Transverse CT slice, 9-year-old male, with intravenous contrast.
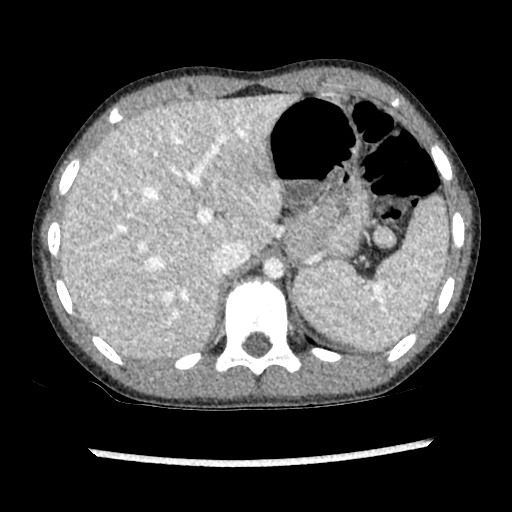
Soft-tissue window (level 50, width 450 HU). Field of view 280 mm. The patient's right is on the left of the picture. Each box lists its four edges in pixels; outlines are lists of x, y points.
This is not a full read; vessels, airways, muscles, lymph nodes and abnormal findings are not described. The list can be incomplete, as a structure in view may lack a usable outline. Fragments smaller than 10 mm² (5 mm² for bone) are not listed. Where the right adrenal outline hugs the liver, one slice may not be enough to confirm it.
Outlined structures:
The liver is at outline (292, 93) (297, 95) (273, 118) (265, 139) (267, 162) (281, 197) (272, 233) (259, 250) (221, 278) (217, 318) (205, 343) (191, 353) (167, 360) (137, 359) (109, 345) (94, 332) (74, 304) (65, 287) (61, 269) (64, 208) (89, 153) (115, 127) (148, 106). The spinal canal is at left=241, top=332, right=273, bottom=358. Stomach: outline (306, 95) (325, 96) (339, 102) (347, 111) (357, 136) (354, 168) (363, 194) (364, 213) (357, 246) (347, 259) (328, 254) (328, 222) (320, 213) (310, 207) (298, 208) (284, 201) (270, 166) (267, 137) (274, 120) (290, 103). The pancreas is at left=284, top=210, right=327, bottom=260. Spleen: outline (432, 194) (440, 196) (445, 204) (447, 254) (435, 295) (418, 324) (390, 346) (376, 351) (351, 347) (317, 331) (294, 301) (292, 285) (297, 273) (303, 268) (336, 259) (346, 262) (368, 282) (380, 263) (402, 246) (417, 206). Large intestine at outline (360, 96) (387, 109) (420, 137) (432, 153) (442, 180) (435, 191) (422, 197) (396, 224) (382, 222) (374, 215) (358, 176) (356, 162) (360, 136) (349, 104). The bones are at left=48, top=223, right=59, bottom=253; left=56, top=281, right=71, bottom=312; outline (74, 160) (76, 160) (79, 163) (79, 168) (71, 185) (63, 193) (60, 190) (60, 179) (66, 167); left=93, top=337, right=120, bottom=363; left=110, top=109, right=121, bottom=122; left=176, top=353, right=199, bottom=369; outline (255, 280) (269, 282) (283, 296) (287, 319) (285, 340) (299, 361) (299, 367) (294, 371) (277, 364) (269, 365) (259, 373) (245, 365) (235, 365) (223, 371) (216, 367) (227, 344) (226, 300) (237, 286) with a hole (253, 331) (263, 332) (272, 342) (271, 349) (259, 358) (248, 355) (241, 347) (243, 340); left=313, top=348, right=339, bottom=361; outline (411, 334) (415, 337) (415, 340) (411, 347) (398, 358) (390, 360) (389, 353) (394, 346) (399, 341); left=393, top=100, right=397, bottom=105; outline (434, 147) (439, 148) (449, 162) (451, 176) (448, 179) (442, 175) (434, 161) (432, 156) (432, 149); left=438, top=278, right=453, bottom=311; left=452, top=214, right=463, bottom=246. Skin surface at outline (328, 58) (368, 64) (400, 82) (438, 124) (469, 176) (479, 206) (480, 240) (467, 301) (454, 328) (437, 350) (401, 384) (379, 397) (364, 401) (293, 409) (176, 409) (140, 403) (108, 388) (74, 358) (58, 337) (42, 304) (34, 276) (32, 230) (36, 210) (63, 151) (102, 102) (127, 84) (146, 76) (194, 66) (265, 70).